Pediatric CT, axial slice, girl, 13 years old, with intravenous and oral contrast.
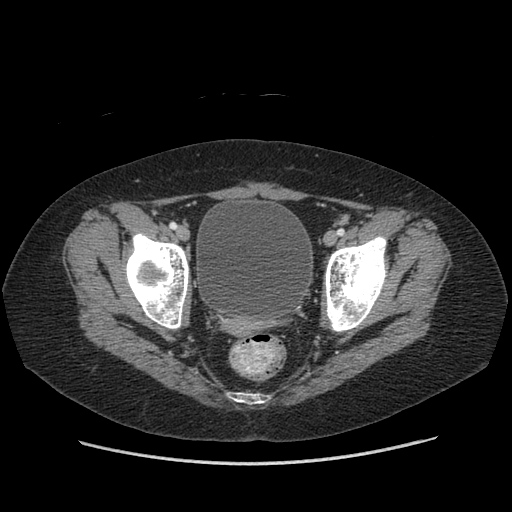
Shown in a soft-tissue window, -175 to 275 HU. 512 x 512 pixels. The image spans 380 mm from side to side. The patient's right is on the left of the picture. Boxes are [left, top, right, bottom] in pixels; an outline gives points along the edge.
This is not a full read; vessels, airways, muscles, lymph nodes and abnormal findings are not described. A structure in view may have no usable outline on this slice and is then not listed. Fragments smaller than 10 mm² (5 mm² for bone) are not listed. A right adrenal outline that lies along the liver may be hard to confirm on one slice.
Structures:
- Bladder: outline 238,199 268,200 286,207 302,223 311,244 313,259 307,291 294,310 277,319 264,321 246,314 218,314 203,300 198,288 196,254 202,221 216,204
- Rectum: [229, 333, 285, 381]
- Bone: outline 139,233 153,241 175,244 184,253 188,279 181,306 180,324 177,327 167,327 149,317 128,283 126,265 133,253 133,238; [226, 391, 270, 405]; outline 377,237 385,240 383,250 385,276 379,293 368,313 357,325 336,330 332,327 327,314 325,276 328,262 336,251 360,246
- Body surface (skin): outline 228,139 294,142 350,154 420,182 460,210 487,243 507,291 499,332 484,366 451,387 380,421 329,437 293,442 189,441 145,433 99,415 36,375 26,365 18,349 2,296 2,283 21,243 41,214 64,193 96,174 174,148